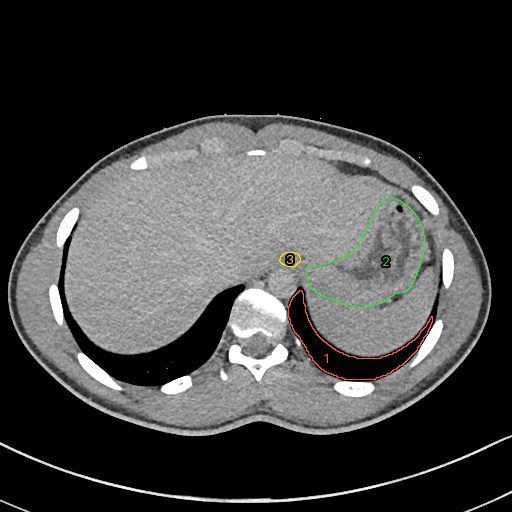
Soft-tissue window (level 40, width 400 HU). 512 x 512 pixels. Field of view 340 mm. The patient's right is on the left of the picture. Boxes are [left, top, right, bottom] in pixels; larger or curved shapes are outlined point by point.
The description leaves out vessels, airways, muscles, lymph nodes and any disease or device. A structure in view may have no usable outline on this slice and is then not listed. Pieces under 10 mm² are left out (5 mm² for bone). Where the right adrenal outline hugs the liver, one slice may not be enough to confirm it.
Pediatric CT, axial slice, male, 15 years old, with contrast.
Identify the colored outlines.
1: left lung
2: stomach
3: esophagus
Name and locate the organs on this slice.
| Label | Position |
|---|---|
| Vertebral canal | [248, 336, 268, 355] |
| Right lung | outline 228,289 231,291 231,308 212,353 188,373 157,385 139,385 111,375 82,350 65,317 66,308 86,338 106,352 122,356 147,354 184,335 208,305; area 23.2 cm² |
| Left lung | outline 299,290 303,293 305,311 316,333 336,350 357,358 379,358 391,354 413,340 431,316 432,322 417,350 390,373 375,379 344,379 321,369 312,360 300,338 294,332 288,317 288,306 292,297; area 15.7 cm² |
| Esophagus | [279, 252, 300, 267]; area 1.2 cm² |
| Liver | outline 220,156 314,158 327,162 349,177 372,178 397,188 399,193 387,194 376,204 356,243 344,255 310,264 297,250 285,250 268,270 215,293 190,326 169,342 136,354 118,353 99,345 78,324 65,294 68,252 80,222 104,197 137,176 171,164; area 173.1 cm² |
| Spleen | outline 430,267 434,274 434,291 427,318 413,336 390,351 372,356 346,351 326,338 310,315 307,301 313,296 357,310 381,310 406,296; area 24.0 cm² |
| Stomach | outline 387,197 406,204 419,219 423,230 423,255 411,286 385,301 366,307 349,305 316,293 308,283 306,269 348,255 359,242 379,204; area 33.2 cm² |
| Bone | [49, 285, 62, 324]; outline 74,208 77,208 78,210 77,219 65,240 59,246 56,242 57,230 66,214; outline 80,353 85,355 102,369 120,387 120,389 111,388 91,376 79,362 77,356; [131, 157, 146, 169]; [161, 376, 191, 394]; outline 278,344 281,344 286,349 286,358 282,362 270,366 263,373 259,380 257,380 243,364 232,362 229,359 229,350 233,345 239,346 240,352 244,356 248,356 253,359 264,359 271,354; outline 232,324 235,324 242,330 253,327 260,327 269,332 271,335 269,336 259,330 247,337 240,337 234,332; outline 253,288 263,290 281,303 285,310 284,321 281,321 277,317 274,317 267,313 262,313 259,309 253,307 253,305 247,300 238,299 243,292; [248, 150, 264, 155]; [334, 381, 373, 396]; outline 438,320 440,320 442,323 442,329 437,341 430,351 420,361 415,365 411,365 432,327; outline 414,186 420,186 432,196 438,206 438,212 436,214 432,213 427,209 414,195 412,191 412,188; [442, 249, 454, 287] |
| Body surface (skin) | outline 218,114 295,116 374,136 412,157 446,192 483,252 489,272 491,299 485,325 474,346 430,392 390,417 341,433 317,435 256,421 220,433 180,435 144,427 93,407 58,382 29,352 12,322 8,283 14,259 34,226 74,182 109,153 163,128 |